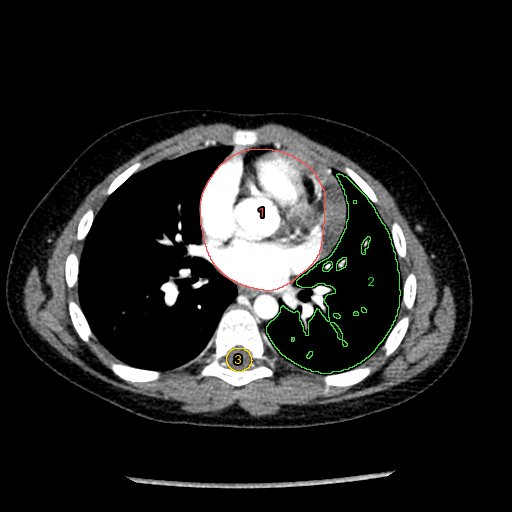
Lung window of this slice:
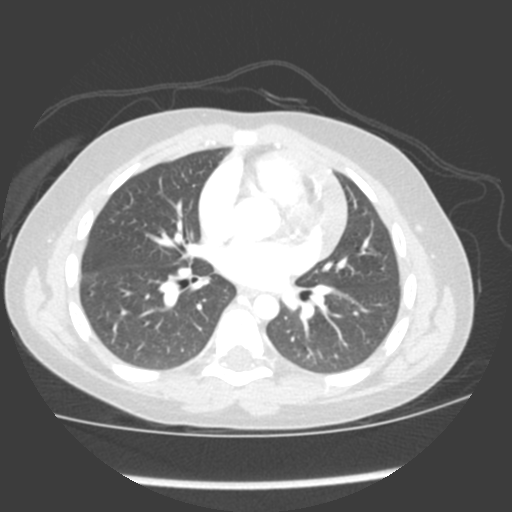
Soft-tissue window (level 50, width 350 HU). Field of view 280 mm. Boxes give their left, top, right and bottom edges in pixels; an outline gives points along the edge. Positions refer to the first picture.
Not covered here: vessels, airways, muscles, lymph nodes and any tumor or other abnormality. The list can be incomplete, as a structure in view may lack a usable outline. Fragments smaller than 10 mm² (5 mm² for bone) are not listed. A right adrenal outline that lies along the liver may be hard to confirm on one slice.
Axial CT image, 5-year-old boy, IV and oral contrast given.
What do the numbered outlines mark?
1: heart
2: left lung
3: vertebral canal
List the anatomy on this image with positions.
- Right lung: outline (222, 147) (229, 151) (207, 178) (199, 194) (199, 240) (185, 242) (180, 220) (172, 238) (163, 232) (153, 239) (162, 246) (181, 244) (185, 249) (181, 255) (183, 258) (200, 258) (209, 263) (217, 274) (235, 287) (235, 296) (222, 311) (203, 348) (190, 359) (168, 369) (150, 369) (128, 363) (99, 339) (80, 302) (80, 264) (94, 220) (109, 197) (130, 177) (160, 162) with a hole (180, 267) (189, 267) (192, 277) (178, 282) (181, 292) (176, 303) (167, 308) (159, 286) with a hole (203, 275) (210, 281) (192, 290) (189, 284)
- Heart: outline (248, 149) (278, 150) (297, 158) (313, 170) (324, 190) (324, 223) (319, 254) (293, 281) (273, 290) (248, 287) (225, 276) (208, 255) (200, 224) (200, 200) (208, 180) (226, 159)
- Vertebral canal: left=226, top=348, right=252, bottom=371
- Esophagus: left=241, top=287, right=257, bottom=298
- Left lung: outline (338, 173) (346, 176) (367, 197) (389, 233) (399, 272) (399, 307) (391, 328) (368, 357) (348, 369) (320, 373) (301, 367) (282, 355) (266, 333) (266, 326) (282, 305) (299, 312) (306, 335) (308, 321) (316, 308) (329, 320) (324, 298) (335, 290) (323, 283) (301, 287) (296, 280) (332, 253) (346, 227) (348, 204) (336, 176) with a hole (343, 257) (346, 264) (337, 270) (336, 264)
- Bone: left=65, top=255, right=78, bottom=285; outline (72, 303) (79, 308) (89, 328) (89, 332) (86, 339) (83, 339) (80, 336) (73, 324) (69, 309); left=77, top=212, right=92, bottom=238; outline (135, 164) (138, 164) (137, 168) (114, 190) (109, 192) (108, 190) (112, 182) (120, 174); left=114, top=365, right=156, bottom=382; outline (213, 363) (216, 363) (225, 369) (230, 369) (235, 372) (250, 371) (264, 367) (270, 370) (271, 374) (268, 376) (253, 379) (246, 384) (233, 385) (220, 377) (214, 375) (205, 375) (203, 373) (204, 369); left=216, top=310, right=262, bottom=357; left=234, top=131, right=253, bottom=143; left=327, top=369, right=368, bottom=386; outline (348, 169) (350, 169) (359, 176) (371, 188) (376, 197) (375, 200) (371, 199) (349, 175) (347, 172); outline (403, 319) (407, 320) (407, 327) (405, 333) (397, 347) (392, 352) (388, 353) (386, 345) (387, 340) (396, 325); left=392, top=225, right=406, bottom=255; left=404, top=275, right=416, bottom=307
- Body surface (skin): outline (188, 109) (239, 113) (293, 112) (328, 118) (383, 140) (413, 165) (457, 236) (471, 282) (472, 312) (467, 337) (458, 356) (441, 377) (404, 403) (342, 423) (293, 429) (200, 427) (153, 421) (121, 409) (69, 382) (28, 348) (8, 311) (5, 281) (14, 245) (35, 206) (73, 161) (102, 135) (133, 120)